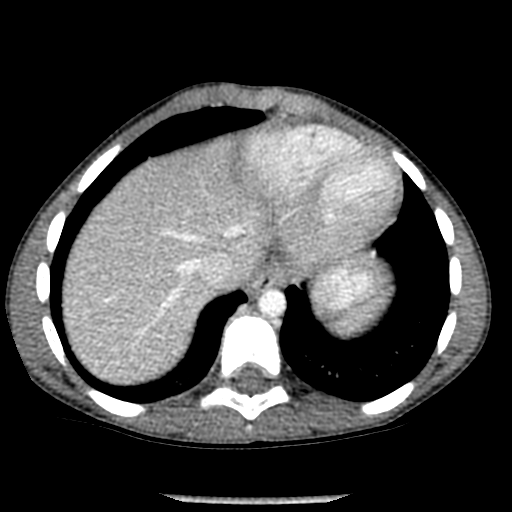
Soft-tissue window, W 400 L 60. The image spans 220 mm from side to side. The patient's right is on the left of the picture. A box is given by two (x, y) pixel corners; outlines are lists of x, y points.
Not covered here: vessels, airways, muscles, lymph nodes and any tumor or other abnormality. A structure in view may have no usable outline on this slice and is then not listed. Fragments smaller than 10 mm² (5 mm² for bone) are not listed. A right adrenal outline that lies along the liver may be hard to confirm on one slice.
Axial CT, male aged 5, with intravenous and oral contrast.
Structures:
[{"structure": "spinal canal", "location": ["(236, 364)-(264, 392)"]},
{"structure": "right lung", "location": ["outline (221, 107) (253, 110) (255, 121) (245, 127) (148, 155) (133, 165) (92, 206) (69, 246) (59, 287) (64, 339) (79, 365) (95, 379) (110, 386) (142, 386) (167, 376) (188, 353) (205, 308) (216, 299) (234, 292) (245, 295) (245, 300) (235, 307) (223, 324) (215, 357) (195, 384) (151, 401) (128, 401) (115, 397) (92, 386) (81, 376) (68, 356) (54, 323) (50, 269) (64, 224) (89, 186) (147, 131) (179, 114)"]},
{"structure": "left lung", "location": ["outline (406, 176) (419, 189) (431, 210) (445, 246) (449, 286) (445, 317) (429, 357) (413, 377) (374, 399) (346, 399) (302, 379) (284, 357) (280, 332) (288, 308) (286, 290) (294, 286) (304, 292) (313, 318) (329, 337) (338, 342) (353, 342) (377, 331) (399, 292) (396, 268) (377, 244) (398, 219) (404, 201)"]},
{"structure": "heart", "location": ["outline (302, 121) (328, 122) (360, 136) (385, 153) (401, 172) (402, 203) (394, 221) (356, 251) (312, 269) (296, 263) (283, 248) (271, 207) (246, 187) (240, 156) (240, 141) (248, 131) (270, 124)"]},
{"structure": "esophagus", "location": ["(247, 263)-(286, 294)"]},
{"structure": "liver", "location": ["outline (238, 134) (241, 181) (247, 194) (268, 208) (274, 231) (260, 262) (242, 284) (209, 299) (202, 306) (183, 355) (166, 372) (138, 384) (116, 384) (99, 378) (74, 352) (62, 311) (66, 265) (82, 226) (99, 202) (144, 162)"]},
{"structure": "spleen", "location": ["outline (392, 284) (395, 287) (388, 305) (382, 314) (366, 330) (357, 335) (346, 338) (336, 337) (327, 330) (324, 325) (327, 320) (338, 318) (360, 308)"]},
{"structure": "stomach", "location": ["outline (364, 255) (373, 256) (385, 263) (391, 275) (390, 281) (366, 300) (341, 313) (331, 317) (318, 315) (311, 300) (311, 291) (317, 279) (328, 270)"]},
{"structure": "bones", "location": ["(36, 263)-(49, 300)", "(42, 317)-(64, 363)", "(46, 212)-(64, 251)", "outline (115, 146) (117, 146) (119, 149) (112, 159) (83, 190) (78, 190) (78, 184) (87, 169) (100, 156)", "outline (92, 391) (100, 392) (123, 402) (135, 404) (142, 409) (134, 416) (122, 416) (112, 413) (99, 405) (93, 399) (90, 395)", "outline (278, 386) (281, 387) (285, 392) (287, 399) (267, 407) (253, 419) (248, 419) (236, 409) (223, 404) (209, 404) (204, 407) (201, 403) (203, 398) (219, 388) (226, 388) (240, 395) (245, 394) (250, 398) (257, 394) (261, 395)", "outline (246, 316) (257, 317) (268, 323) (272, 328) (279, 357) (279, 371) (276, 374) (270, 373) (258, 363) (251, 361) (246, 361) (227, 376) (222, 374) (221, 352) (226, 329) (233, 321) (233, 318)", "outline (406, 384) (411, 384) (412, 389) (403, 401) (394, 407) (376, 414) (368, 414) (363, 410) (363, 407) (365, 405) (386, 396)", "(393, 151)-(425, 188)", "(435, 208)-(453, 243)", "(438, 313)-(456, 352)", "(450, 257)-(461, 294)"]},
{"structure": "skin surface", "location": ["outline (203, 83) (289, 86) (337, 100) (396, 136) (443, 185) (477, 240) (491, 296) (491, 315) (485, 340) (469, 365) (451, 382) (404, 415) (378, 427) (317, 439) (240, 445) (186, 443) (135, 433) (85, 415) (57, 400) (37, 384) (19, 352) (2, 302) (6, 276) (25, 230) (53, 191) (115, 131) (162, 99)"]}]